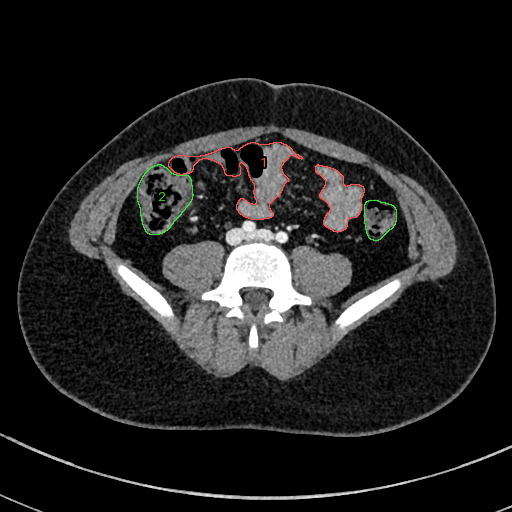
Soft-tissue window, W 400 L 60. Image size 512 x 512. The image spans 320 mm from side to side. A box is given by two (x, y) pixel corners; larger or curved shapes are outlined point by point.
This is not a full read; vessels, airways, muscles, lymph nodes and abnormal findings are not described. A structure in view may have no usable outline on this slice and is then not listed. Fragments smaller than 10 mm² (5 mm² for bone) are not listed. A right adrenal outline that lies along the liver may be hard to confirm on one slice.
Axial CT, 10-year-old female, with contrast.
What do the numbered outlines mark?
1: small bowel
2: large bowel
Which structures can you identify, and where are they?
- Small bowel: outline (250, 142) (259, 144) (281, 142) (302, 157) (301, 159) (290, 155) (281, 166) (283, 173) (289, 179) (279, 195) (269, 204) (273, 215) (268, 218) (251, 219) (243, 216) (236, 209) (240, 198) (253, 204) (256, 202) (253, 193) (254, 184) (241, 162) (240, 174) (236, 176) (226, 175) (219, 163) (207, 158) (200, 159) (189, 173) (179, 174) (168, 166) (169, 160) (177, 155) (199, 156) (225, 147) (237, 150); outline (317, 164) (337, 170) (343, 176) (343, 183) (346, 186) (350, 184) (359, 184) (364, 188) (359, 214) (356, 217) (349, 218) (347, 220) (346, 228) (341, 231) (333, 231) (323, 224) (324, 217) (330, 207) (319, 196) (325, 184) (325, 180) (315, 171) (315, 166); area 23.4 cm²
- Large bowel: outline (157, 164) (163, 165) (174, 174) (188, 175) (191, 179) (193, 195) (189, 204) (167, 230) (159, 234) (149, 234) (142, 224) (137, 201) (137, 187) (144, 173); (364, 200)-(396, 240); area 15.4 cm²
- Bone: outline (121, 265) (126, 267) (157, 291) (170, 307) (172, 315) (162, 315) (138, 294) (118, 272) (118, 267); outline (252, 243) (274, 246) (282, 252) (289, 264) (291, 286) (299, 294) (307, 296) (311, 300) (309, 304) (294, 303) (279, 313) (281, 321) (266, 323) (264, 318) (272, 311) (269, 302) (274, 294) (268, 287) (243, 286) (238, 290) (242, 300) (238, 307) (242, 317) (228, 316) (230, 307) (222, 306) (216, 300) (202, 298) (204, 293) (214, 290) (222, 282) (230, 254) (239, 246); (249, 326)-(257, 347); outline (394, 280) (397, 280) (399, 282) (399, 286) (394, 292) (377, 305) (350, 324) (343, 327) (341, 327) (336, 322) (343, 312) (352, 304)
- Body surface (skin): outline (234, 78) (252, 78) (276, 84) (317, 84) (366, 102) (399, 125) (427, 152) (467, 206) (491, 265) (495, 290) (493, 336) (481, 364) (464, 389) (428, 417) (392, 431) (357, 437) (259, 429) (193, 431) (138, 427) (108, 419) (76, 403) (60, 392) (33, 360) (18, 317) (18, 280) (30, 241) (54, 198) (100, 149) (147, 111) (192, 88)